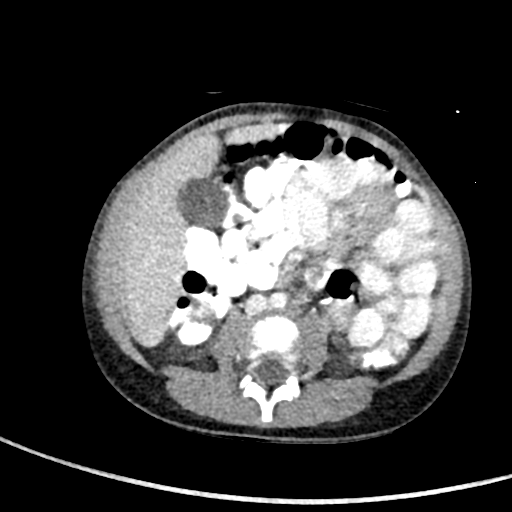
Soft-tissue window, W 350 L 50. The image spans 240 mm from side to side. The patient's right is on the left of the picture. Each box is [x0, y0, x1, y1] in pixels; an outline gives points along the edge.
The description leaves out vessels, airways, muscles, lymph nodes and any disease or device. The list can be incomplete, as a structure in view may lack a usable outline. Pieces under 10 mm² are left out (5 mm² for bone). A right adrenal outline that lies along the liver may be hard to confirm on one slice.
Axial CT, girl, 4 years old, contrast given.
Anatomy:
The liver is at outline 270,124 286,125 272,135 223,145 211,173 192,175 178,184 175,202 184,219 184,236 175,297 160,341 151,347 140,345 123,318 115,281 116,241 131,198 165,159 193,140 212,134 219,137 235,128. Large intestine: outline 191,269 200,272 210,284 216,286 230,299 224,315 215,324 207,339 199,345 188,345 179,341 169,328 182,278 186,271; outline 301,120 324,122 377,145 407,173 411,182 410,193 398,197 389,172 373,162 355,162 341,156 327,159 317,170 310,171 305,167 295,168 285,161 256,159 237,171 238,196 253,212 252,226 245,233 236,226 224,229 222,227 230,215 231,199 227,189 216,178 224,148 275,136; outline 330,264 337,264 347,267 353,270 358,276 360,280 360,290 359,298 355,304 337,302 329,307 325,307 318,302 320,296 320,290 318,288 319,281 324,269; outline 379,344 384,344 394,354 399,354 404,351 405,356 397,363 384,368 373,370 364,370 350,363 350,354 357,351 369,350. Gallbladder at outline 197,176 204,176 215,180 223,187 229,198 229,212 226,218 215,227 203,228 194,225 186,218 178,205 178,188 184,181. Small intestine at outline 340,158 353,164 374,164 384,169 399,200 419,198 427,202 437,212 443,227 448,278 439,313 408,348 398,352 385,342 364,349 353,347 332,324 329,312 334,306 347,304 359,308 362,305 362,279 348,265 294,248 281,260 272,287 249,287 238,295 232,295 212,283 199,269 183,264 189,229 207,230 217,235 236,229 244,235 254,227 257,210 244,194 244,178 248,171 284,163 294,170 303,169 314,174 324,163; [304, 268, 319, 290]. The bones are at outline 246,376 249,376 253,382 263,389 265,393 264,398 267,401 271,399 274,391 283,385 290,376 294,376 297,379 299,392 296,396 289,400 283,399 277,401 273,405 271,410 271,419 269,421 263,421 262,411 259,403 251,396 245,396 244,389 240,385 240,383; outline 275,316 284,317 292,322 297,329 297,336 291,342 290,347 284,352 269,350 251,357 250,355 252,351 258,348 253,342 254,336 252,329 258,321. Skin surface at outline 258,100 340,110 363,116 385,127 413,152 427,170 451,204 465,233 472,269 472,302 460,359 433,403 413,420 386,435 346,443 293,444 225,439 179,429 154,419 122,396 102,373 88,344 80,306 81,268 92,226 110,190 135,162 182,125 220,106.